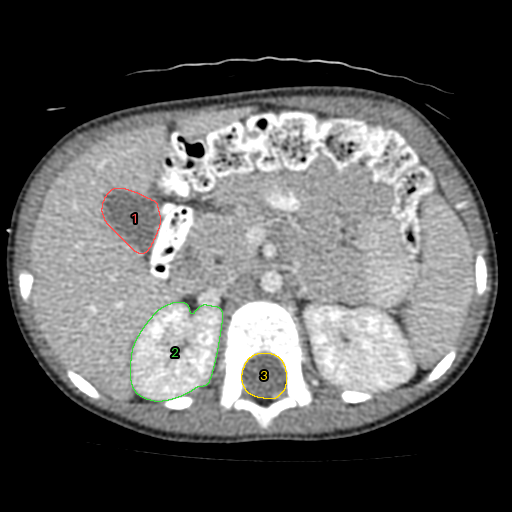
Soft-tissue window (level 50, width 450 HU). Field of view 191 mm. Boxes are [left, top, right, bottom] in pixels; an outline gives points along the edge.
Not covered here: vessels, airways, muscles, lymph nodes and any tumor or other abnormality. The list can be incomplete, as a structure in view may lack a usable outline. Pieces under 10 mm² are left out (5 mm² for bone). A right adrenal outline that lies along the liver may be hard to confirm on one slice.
CT, axial slice, 2-year-old male, IV and oral contrast given.
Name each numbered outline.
1: gallbladder
2: right kidney
3: spinal canal
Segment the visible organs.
| Structure | Location |
|---|---|
| Liver | outline 151,124 164,124 166,133 148,191 144,193 114,185 104,193 99,203 101,219 106,227 127,248 144,259 150,278 166,282 177,296 159,306 136,334 128,360 128,382 133,397 123,401 105,394 66,366 38,329 32,309 34,280 30,250 42,202 59,172 92,144; outline 254,105 257,106 255,110 236,117 211,130 202,133 185,133 179,130 174,124 174,120 179,118 215,110 |
| Gallbladder | outline 113,188 125,188 137,192 157,203 160,215 159,228 151,246 144,253 134,251 104,220 101,211 102,202 106,194 |
| Right kidney | outline 172,302 186,303 191,313 203,304 219,307 222,323 218,348 206,385 172,399 154,401 140,396 132,387 131,352 147,321 158,309 |
| Large intestine | outline 274,110 354,118 398,131 418,152 436,180 436,190 423,197 419,204 419,252 412,253 403,243 400,225 391,212 393,188 386,183 372,181 369,169 360,163 353,163 339,173 332,161 321,153 305,171 288,167 254,169 217,180 198,201 191,225 169,266 169,276 166,279 152,277 148,272 146,254 162,222 162,196 156,181 168,134 174,130 185,135 205,134 260,112 |
| Duodenum | outline 188,236 200,260 214,273 222,274 235,270 257,256 260,258 261,263 255,269 238,276 222,288 205,288 191,295 180,294 172,286 170,280 171,267 |
| Pancreas | outline 214,212 227,212 244,218 249,225 246,233 247,238 255,248 254,253 247,261 222,272 212,270 205,263 197,252 192,238 192,227 195,221 204,214 |
| Small intestine | outline 320,155 330,160 338,175 358,164 366,169 372,183 390,188 389,213 397,223 401,244 419,258 409,293 398,306 388,308 368,301 353,305 298,297 288,284 285,275 289,266 280,255 270,230 249,215 210,206 203,201 221,180 280,169 305,174 |
| Spinal canal | outline 257,353 274,354 282,360 285,366 285,388 275,398 254,396 248,393 242,384 241,374 244,364 249,357 |
| Left kidney | outline 311,301 348,308 372,304 384,310 399,326 409,344 416,365 413,375 401,385 384,392 359,391 330,384 316,367 306,331 303,308 |
| Spleen | outline 434,193 448,202 468,234 474,279 467,315 453,345 425,370 419,365 400,313 420,268 421,205 |
| Bones | [19, 273, 33, 299]; [68, 371, 98, 397]; [165, 396, 192, 409]; outline 254,301 274,303 290,312 303,357 301,374 311,398 306,405 296,404 283,409 265,427 249,410 237,409 232,404 226,408 220,402 226,373 224,354 227,331 232,315 246,303 with a hole 262,350 275,354 287,371 288,396 268,408 238,398 243,386 243,364; [342, 390, 370, 402]; [428, 350, 455, 381]; [475, 255, 486, 293] |
| Skin surface | outline 304,84 359,86 402,98 435,125 469,172 483,200 493,232 497,291 487,332 468,367 447,390 412,413 372,431 331,440 233,444 173,442 126,429 77,404 54,384 30,351 16,321 2,272 2,247 12,211 36,164 69,131 116,110 236,90 |